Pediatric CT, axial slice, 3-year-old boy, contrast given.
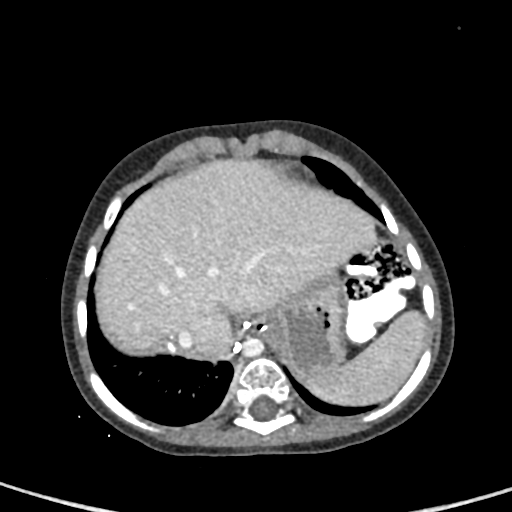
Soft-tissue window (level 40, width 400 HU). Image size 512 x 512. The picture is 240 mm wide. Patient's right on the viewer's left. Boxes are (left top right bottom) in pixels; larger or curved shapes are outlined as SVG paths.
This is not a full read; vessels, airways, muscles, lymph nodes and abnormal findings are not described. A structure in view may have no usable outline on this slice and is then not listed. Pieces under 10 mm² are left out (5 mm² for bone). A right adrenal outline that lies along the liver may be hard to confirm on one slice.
On this slice:
The right lung is at outline M91 296L101 335L123 356H177L208 362L213 366L220 362L229 363L233 373L219 404L198 421L167 425L144 417L120 401L106 385L90 356L88 314Z. Liver: outline M219 160L268 161L275 171L353 204L373 224V249L370 253L354 251L331 270L265 309L232 315L229 318L231 347L222 358L199 359L174 353L127 354L109 340L100 323L95 283L102 255L120 219L138 197L161 182L204 163Z. Spinal canal at (250 396 276 420). The esophagus is at (250 319 271 334). Heart at (274 161 302 177). Stomach: outline M324 276L333 279L339 295L343 358L330 371L302 376L288 360L277 309L281 302Z. Left lung at outline M293 380L303 385L315 396L326 402L344 406L364 407L366 409L359 413L343 416L321 413L311 408L300 397L293 385Z; outline M304 156H315L327 160L343 170L376 204L381 212L382 221L374 218L349 200L336 195L321 185L313 173L302 162V158Z. The spleen is at outline M409 311L419 312L423 317L424 336L412 370L395 393L376 403L354 405L333 403L311 391L309 380L354 358L379 338L397 317Z. Large intestine at outline M381 238H389L399 245L416 284L412 289L401 290L407 298L405 307L389 321L377 322L375 336L364 343L352 344L344 337L341 297L334 272L352 254H371Z. Skeleton: (77 301 86 335); (85 246 96 275); outline M92 374L99 378L112 396L139 422L145 424L152 429L136 425L124 419L113 411L95 391L91 382Z; (104 199 120 228); outline M260 358L270 360L279 368L284 376V380L278 386L283 387L286 385L288 387L287 397L277 401L266 393H260L247 406V413L257 422H268L278 416L291 415L293 417L291 422L266 434L240 426L234 421L237 418H243V412L246 409V406L238 400L237 395L239 389H247L240 382V377L251 362Z; outline M427 351L429 352L430 356L429 364L425 373L416 386L394 407L373 419L365 420L364 418L386 407L392 402L408 381L417 367L422 356Z; (382 205 398 233); (407 244 420 269); (423 285 433 317). Outer skin contour: outline M260 120H293L331 130L357 145L390 177L422 221L443 262L454 315L451 357L440 382L426 402L396 427L367 441L305 455L186 457L163 453L104 420L88 404L74 380L66 356L61 321L62 285L70 250L96 190L112 168L129 153L178 130Z.